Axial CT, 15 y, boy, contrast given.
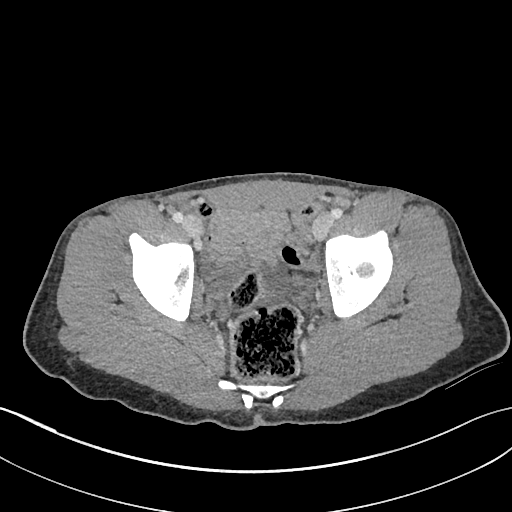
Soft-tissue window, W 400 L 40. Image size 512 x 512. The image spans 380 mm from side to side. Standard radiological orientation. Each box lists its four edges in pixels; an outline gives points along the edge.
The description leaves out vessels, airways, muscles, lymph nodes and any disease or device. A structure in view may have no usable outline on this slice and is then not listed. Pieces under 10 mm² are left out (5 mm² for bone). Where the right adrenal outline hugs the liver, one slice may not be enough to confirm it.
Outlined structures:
Small bowel: outline (218, 208) (285, 210) (289, 213) (289, 221) (295, 233) (310, 248) (311, 253) (308, 257) (295, 245) (283, 243) (278, 248) (279, 259) (272, 270) (249, 264) (228, 272) (213, 273) (202, 263) (202, 249) (208, 224). Large bowel: left=180, top=198, right=214, bottom=220; left=227, top=267, right=263, bottom=313; outline (285, 244) (289, 244) (295, 247) (314, 268) (314, 270) (300, 271) (286, 266) (281, 260) (279, 254) (280, 248); outline (316, 201) (321, 203) (323, 209) (313, 219) (310, 224) (310, 231) (315, 241) (310, 244) (303, 239) (296, 231) (293, 226) (290, 215) (292, 212) (299, 208). Rectum: outline (282, 302) (294, 305) (303, 316) (298, 341) (299, 374) (289, 381) (275, 383) (250, 383) (234, 379) (229, 372) (228, 341) (233, 320) (259, 306). Bone: outline (133, 233) (153, 246) (176, 242) (187, 244) (191, 248) (194, 264) (192, 295) (189, 312) (184, 320) (175, 320) (158, 311) (136, 285) (132, 274) (133, 255) (129, 243) (129, 237); left=218, top=381, right=235, bottom=389; outline (242, 385) (269, 385) (281, 387) (290, 386) (265, 397) (259, 397) (252, 392) (240, 387); left=242, top=394, right=252, bottom=408; left=272, top=396, right=283, bottom=406; outline (381, 230) (387, 235) (388, 247) (392, 254) (389, 278) (376, 297) (363, 309) (347, 317) (338, 316) (333, 309) (327, 279) (326, 242) (346, 234) (367, 237). Body surface (skin): outline (266, 172) (297, 172) (386, 186) (421, 196) (441, 206) (455, 222) (481, 284) (510, 326) (508, 350) (497, 360) (457, 381) (366, 419) (337, 424) (264, 425) (243, 430) (227, 429) (213, 423) (184, 425) (135, 411) (116, 401) (86, 397) (44, 372) (30, 358) (23, 339) (26, 318) (56, 243) (76, 217) (123, 196) (212, 178).